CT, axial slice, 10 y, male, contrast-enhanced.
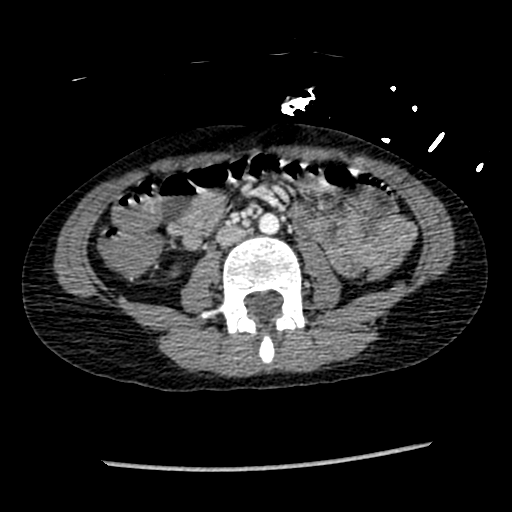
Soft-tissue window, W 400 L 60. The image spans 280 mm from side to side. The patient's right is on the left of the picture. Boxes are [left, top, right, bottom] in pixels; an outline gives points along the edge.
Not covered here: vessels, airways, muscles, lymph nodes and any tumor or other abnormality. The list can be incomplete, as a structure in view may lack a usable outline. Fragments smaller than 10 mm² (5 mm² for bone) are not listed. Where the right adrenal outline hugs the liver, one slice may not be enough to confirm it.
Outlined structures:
Small intestine: outline 255,151 310,163 348,164 378,177 395,192 399,213 416,225 418,235 415,243 407,252 378,251 366,260 357,277 344,277 334,269 315,237 296,225 288,215 293,201 305,202 307,199 277,182 258,181 243,185 230,196 216,228 196,249 187,251 177,247 166,235 161,221 159,174 194,170; 49.5 cm²
Large intestine: outline 144,180 151,180 157,187 159,224 155,229 163,246 143,276 134,281 127,281 105,264 98,251 97,236 104,224 112,223 111,209 116,199; [364, 252, 403, 281]; 16.3 cm²
Bones: [202, 310, 217, 317]; outline 262,237 284,243 296,258 304,323 302,327 296,326 293,329 277,328 276,321 283,315 283,296 270,288 250,292 243,298 246,316 254,322 255,332 252,334 236,330 230,333 222,309 225,300 224,264 235,247 247,240; [259, 336, 273, 362]
Skin surface: outline 277,118 302,118 378,144 437,178 465,203 484,241 487,284 475,315 449,344 429,358 402,369 332,383 277,389 165,391 84,371 63,360 40,340 25,312 22,269 36,230 62,200 116,160 168,134 199,125 257,124